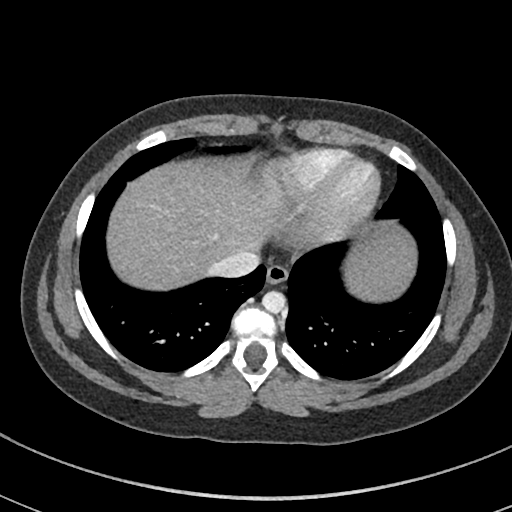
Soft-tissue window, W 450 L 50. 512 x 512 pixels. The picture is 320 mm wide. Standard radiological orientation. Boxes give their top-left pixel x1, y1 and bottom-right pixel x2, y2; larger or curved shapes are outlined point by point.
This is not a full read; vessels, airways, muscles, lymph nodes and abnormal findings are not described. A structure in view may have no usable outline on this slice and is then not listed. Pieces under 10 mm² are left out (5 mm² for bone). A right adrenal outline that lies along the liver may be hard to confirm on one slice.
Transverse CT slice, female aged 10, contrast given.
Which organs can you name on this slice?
Right lung, liver, vertebral canal, heart, esophagus and left lung.
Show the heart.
Outline [312, 145, 343, 146, 360, 153, 379, 170, 381, 188, 372, 211, 354, 233, 298, 253, 289, 253, 270, 243, 273, 218, 258, 191, 253, 171, 265, 157].
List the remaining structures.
Right lung: outline [184, 139, 191, 139, 194, 143, 128, 179, 115, 198, 103, 233, 105, 259, 111, 273, 134, 290, 158, 294, 173, 292, 207, 278, 241, 278, 259, 266, 265, 268, 265, 278, 261, 288, 242, 301, 231, 314, 221, 342, 208, 355, 184, 369, 158, 371, 127, 357, 98, 324, 80, 278, 80, 249, 94, 203, 122, 165, 143, 150] with a hole [163, 337, 167, 340, 164, 344, 152, 343]
Liver: outline [258, 152, 261, 153, 252, 165, 250, 175, 270, 217, 269, 232, 259, 251, 231, 253, 212, 264, 200, 278, 169, 290, 145, 289, 119, 278, 108, 257, 106, 232, 118, 198, 134, 179, 168, 162, 237, 160]; outline [383, 220, 396, 221, 411, 235, 417, 247, 417, 262, 413, 277, 400, 296, 386, 302, 370, 302, 347, 289, 342, 266, 354, 238, 370, 223]
Vertebral canal: x1=244 y1=343 x2=266 y2=367
Esophagus: x1=266 y1=265 x2=287 y2=284
Left lung: outline [401, 166, 421, 181, 439, 215, 445, 249, 445, 274, 435, 310, 415, 342, 390, 365, 354, 379, 327, 375, 305, 361, 288, 340, 286, 320, 290, 311, 290, 273, 304, 255, 341, 247, 335, 273, 341, 289, 352, 300, 368, 306, 383, 306, 403, 298, 418, 275, 420, 246, 400, 217, 378, 215, 398, 183]
Bone: outline [77, 290, 82, 294, 93, 319, 115, 357, 108, 353, 98, 343, 84, 323, 76, 303, 75, 294]; outline [90, 195, 93, 196, 93, 203, 85, 226, 81, 233, 78, 235, 76, 231, 76, 224, 79, 209, 84, 200]; outline [159, 131, 162, 131, 164, 133, 164, 141, 161, 141, 142, 149, 138, 149, 137, 145, 143, 139]; outline [227, 341, 229, 342, 229, 350, 221, 357, 214, 366, 199, 374, 190, 376, 185, 375, 187, 370, 208, 357, 221, 344]; outline [248, 308, 256, 308, 263, 311, 273, 319, 274, 330, 271, 335, 277, 360, 276, 365, 253, 391, 249, 382, 232, 362, 238, 342, 241, 338, 241, 335, 237, 333, 234, 328, 233, 321, 241, 311] with a hole [254, 340, 262, 344, 267, 351, 267, 357, 263, 364, 266, 371, 261, 375, 247, 374, 242, 371, 242, 368, 246, 364, 243, 359, 243, 351, 245, 347]; outline [284, 343, 290, 347, 317, 374, 317, 379, 308, 377, 292, 365, 282, 352, 282, 345]; outline [394, 146, 404, 152, 412, 160, 415, 165, 413, 169, 398, 162, 390, 156, 389, 154]; outline [436, 316, 439, 316, 439, 324, 433, 337, 422, 352, 406, 367, 393, 375, 390, 375, 401, 363, 404, 357, 421, 337]; x1=444 y1=220 x2=456 y2=263
Body surface (skin): outline [207, 94, 299, 96, 378, 108, 419, 130, 456, 167, 489, 212, 510, 247, 511, 255, 510, 343, 491, 371, 464, 399, 413, 427, 350, 443, 226, 443, 137, 431, 78, 403, 45, 374, 26, 339, 20, 310, 20, 288, 32, 236, 52, 196, 79, 158, 122, 121, 168, 100]